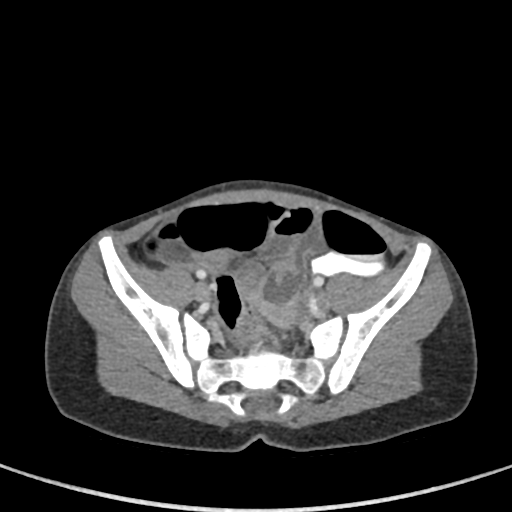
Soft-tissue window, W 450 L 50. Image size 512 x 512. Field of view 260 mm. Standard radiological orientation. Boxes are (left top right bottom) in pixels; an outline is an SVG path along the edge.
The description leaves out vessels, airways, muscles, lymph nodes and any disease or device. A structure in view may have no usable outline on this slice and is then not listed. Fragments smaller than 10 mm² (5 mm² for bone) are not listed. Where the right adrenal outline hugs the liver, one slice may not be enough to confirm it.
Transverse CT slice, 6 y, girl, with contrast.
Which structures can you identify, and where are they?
- Small bowel: outline M172 220L175 223L176 230L180 239L197 259L198 265L196 267H181L160 261L159 257L161 253V243L160 238L154 231L165 222Z; outline M267 200L313 208H340L359 216L374 226L387 242L385 269L372 277L345 271L333 275L311 274L307 278L310 299L305 317L288 327L275 325L246 301L236 275L238 263L254 256L268 238L270 218L264 203Z
- Large bowel: (142 234 159 260); outline M244 200H257L265 209L268 230L264 242L257 248L239 253L221 269L206 268L182 239L177 226L178 213L193 204Z
- Rectum: outline M222 271L233 273L244 304L264 321L273 336L270 339L245 346H237L228 338L212 311L215 289L214 276Z
- Bone: outline M104 237L111 239L119 260L132 279L152 299L177 311L182 331L186 315L207 331V355L210 359L245 358L265 352L309 359L314 356L311 332L333 318L341 320V345L348 330V316L372 307L392 289L419 244H426L430 253L416 289L371 340L343 389L334 393L328 384L330 371L339 354L337 351L321 361L323 380L311 393L291 379H280L271 387L255 389L234 379L223 381L216 393L220 396L240 395L242 413L237 414L226 404L211 399L200 386L197 380L200 363L196 359L188 358L193 380L191 386L183 385L174 377L147 332L112 287L99 245Z; (280 396 294 412)
- Body surface (skin): outline M244 179L284 182L317 190L354 209L411 228L430 238L444 251L463 284L477 350L473 393L457 416L413 433L355 447L295 452L257 444L234 452H207L115 438L73 421L58 409L46 383L45 332L54 292L77 250L95 233L111 224L208 186Z